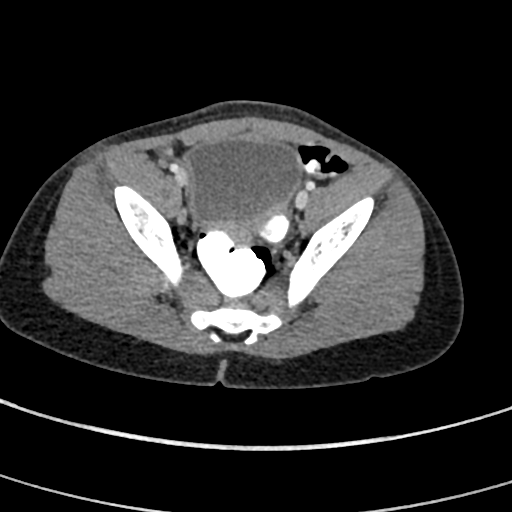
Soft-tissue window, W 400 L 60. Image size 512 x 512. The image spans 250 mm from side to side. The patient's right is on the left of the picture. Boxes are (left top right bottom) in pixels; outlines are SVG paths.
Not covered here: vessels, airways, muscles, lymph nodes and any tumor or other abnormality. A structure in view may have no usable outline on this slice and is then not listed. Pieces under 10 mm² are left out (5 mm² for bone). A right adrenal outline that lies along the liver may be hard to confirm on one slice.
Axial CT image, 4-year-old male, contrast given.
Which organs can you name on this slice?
Urinary bladder and large intestine.
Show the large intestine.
Outline M283 207L287 208L290 215L289 229L285 237L271 248L273 259L280 270L278 274L255 292L239 296L222 293L198 259L196 236L199 230L206 227L227 230L252 228L268 221Z; (297 143 350 180).
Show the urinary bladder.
Outline M235 137L289 146L297 154L300 178L287 200L265 220L245 227L210 225L196 217L190 207L192 176L186 158L197 144Z.
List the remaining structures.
- Bones: outline M118 186L131 188L167 222L182 269L175 284L144 253L124 225L114 195V190Z; outline M221 308L245 309L259 316H268L273 314L281 323L267 333H258L255 341L247 344L245 341L253 331L250 328L238 332H228L216 325L209 324L204 328L199 329L191 321V316L196 311L201 310L211 312Z; outline M366 197L372 199L373 206L363 229L310 291L291 306L288 300L290 275L312 236L320 228Z
- Skin surface: outline M228 100L274 102L309 112L383 154L413 180L445 229L461 277L462 322L457 336L444 353L413 371L342 387L267 392L219 387L195 389L138 381L87 367L55 355L1 326V246L31 198L53 172L102 138Z